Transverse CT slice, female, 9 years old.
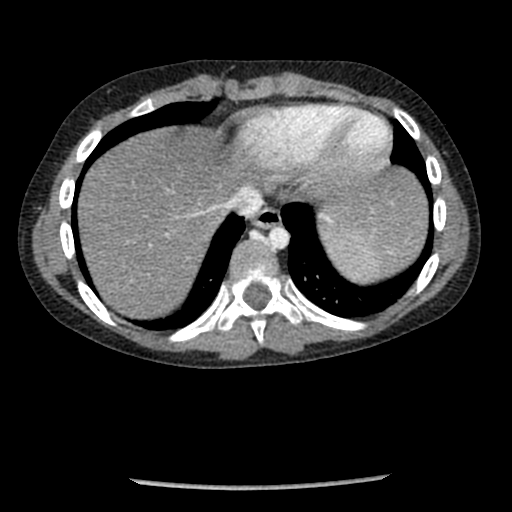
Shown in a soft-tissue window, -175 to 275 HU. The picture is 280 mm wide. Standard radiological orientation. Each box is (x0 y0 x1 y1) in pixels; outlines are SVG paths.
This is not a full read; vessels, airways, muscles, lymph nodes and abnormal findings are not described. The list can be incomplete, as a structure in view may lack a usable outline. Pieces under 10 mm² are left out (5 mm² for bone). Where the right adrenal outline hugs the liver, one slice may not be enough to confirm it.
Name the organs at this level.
Liver, right lung, heart, spinal canal, esophagus, left lung and spleen.
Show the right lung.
Outline M178 102H208L212 104V107L199 117H193L177 123L157 125L132 133L108 147L87 165V161L96 147L102 139L114 129L129 120L151 114L169 104Z; outline M230 216L240 218L243 222V229L231 247L225 271L213 298L204 309L181 325L152 327L153 322L176 316L192 306L188 302L212 241Z.
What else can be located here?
Liver: outline M174 126L207 128L222 135L239 165L255 184L240 187L226 200L224 215L211 235L195 277L182 300L161 315L132 317L111 307L94 281L80 235V195L89 170L106 152L140 134Z; outline M393 166L409 171L418 181L426 202V231L415 258L401 271L380 279V258L369 237L354 225L334 220L317 206Z
Heart: outline M304 102L349 104L380 115L388 123L392 135L391 152L386 163L357 185L318 200L290 199L265 187L239 161L233 146L234 129L245 116L260 108Z
Spinal canal: outline M254 283L263 284L269 292L268 301L266 304L260 307H253L249 305L244 297V292L246 288Z
Esophagus: outline M265 207L277 209L280 218V224L263 229L251 223L253 217L261 209Z
Left lung: outline M288 205L299 206L310 214L315 238L323 257L343 282L356 289L387 287L390 298L383 302L380 309L338 315L328 309L331 306L326 303L327 298L324 295L316 302L296 284L288 265L292 233L282 218L283 208Z; outline M410 273L411 274L408 277H406L401 284L398 286L397 285L394 290L391 291L394 283L398 279Z; outline M396 122H398L409 135L423 161L425 167V175L427 178V187L425 186L416 172L407 165L399 163L392 159V152L394 149V124Z; (413 249 427 271)
Spleen: outline M320 224H342L360 231L368 239L377 255L379 262L377 278L368 283H356L345 277L326 252L318 231Z
Bones: outline M65 179L73 180L74 187L70 205L68 207L63 208L59 203V191Z; outline M63 222L70 227L73 238L74 251L71 257L69 258L64 253L60 239V227Z; outline M95 130H98L101 135L98 142L82 161H77V149L83 140Z; outline M79 282L86 285L92 291L105 308L114 325L102 320L87 305L80 294L78 288Z; (131 99 153 115); outline M259 265L264 267L262 271L265 276L275 278L279 282L280 295L293 306L295 304L285 289L288 280L318 308L363 326L355 330L338 329L308 319L302 311L299 312L301 319L296 323L291 322L278 311L261 313L271 299L272 293L267 284L261 280L252 279L244 288L242 299L257 313L239 315L226 330L219 328L218 318L211 329L200 332L192 338L182 341L170 339L209 309L222 285L228 294V301L223 308L225 310L235 298L232 286L244 279L249 270H254Z; (251 320 265 342); outline M395 109L405 113L413 120L419 130L418 138L413 137L395 116Z; outline M434 254H437L438 257L437 267L426 285L420 291L417 292V281L420 273L426 262Z; (426 157 441 183); outline M439 198L443 200L446 207L445 222L442 229L440 230L437 229L434 224V204Z
Skin surface: outline M204 59L358 62L393 76L417 93L453 140L469 173L477 201L479 257L473 278L460 300L436 320L365 349L300 363L229 369L180 367L134 357L96 343L55 319L37 298L24 274L17 232L24 195L58 128L79 102L111 80L146 68Z